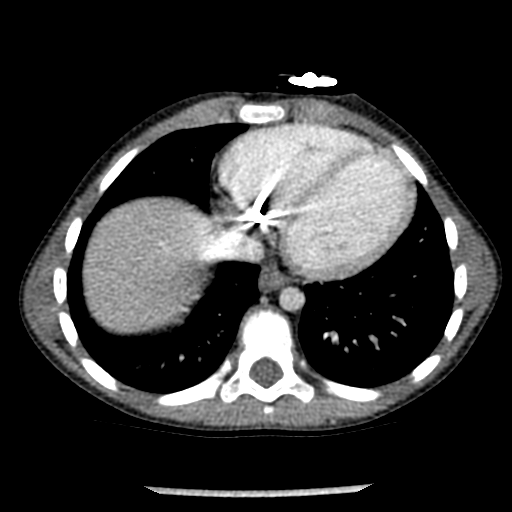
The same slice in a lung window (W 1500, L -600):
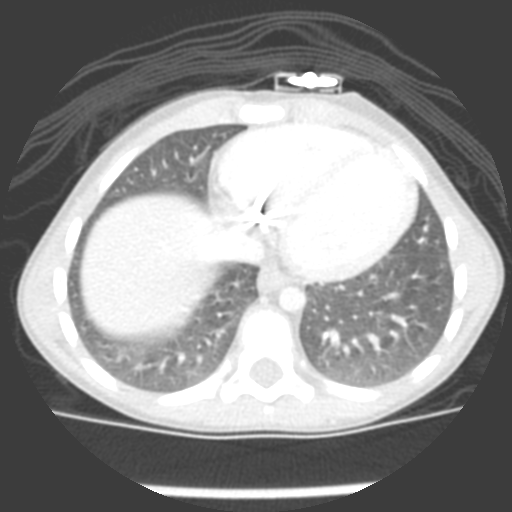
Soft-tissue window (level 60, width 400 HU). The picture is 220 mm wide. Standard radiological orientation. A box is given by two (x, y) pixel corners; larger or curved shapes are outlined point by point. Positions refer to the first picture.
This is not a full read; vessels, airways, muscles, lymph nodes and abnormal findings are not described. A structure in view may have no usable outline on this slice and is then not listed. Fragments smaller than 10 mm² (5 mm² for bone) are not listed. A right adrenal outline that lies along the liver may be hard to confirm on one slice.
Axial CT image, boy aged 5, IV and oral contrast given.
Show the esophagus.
At (259, 268)-(285, 292).
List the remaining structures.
- Right lung: outline (226, 122) (242, 123) (246, 129) (218, 158) (203, 210) (172, 199) (132, 201) (114, 209) (98, 224) (87, 247) (83, 273) (89, 307) (104, 326) (125, 333) (148, 331) (174, 321) (186, 310) (216, 262) (245, 261) (260, 268) (259, 299) (243, 318) (235, 344) (220, 366) (204, 380) (179, 391) (139, 391) (114, 378) (82, 345) (68, 308) (68, 266) (87, 215) (103, 192) (142, 150) (177, 129)
- Liver: outline (160, 197) (187, 202) (216, 222) (218, 243) (212, 272) (186, 316) (179, 322) (142, 333) (106, 330) (94, 320) (83, 287) (84, 263) (94, 229) (104, 215) (122, 204)
- Heart: outline (294, 123) (326, 126) (370, 140) (396, 157) (414, 183) (413, 211) (403, 229) (369, 263) (340, 278) (313, 279) (297, 272) (284, 258) (273, 229) (232, 215) (223, 208) (218, 196) (215, 165) (230, 144) (252, 130)
- Spinal canal: (252, 360)-(281, 385)
- Left lung: outline (420, 189) (426, 193) (441, 220) (453, 275) (453, 301) (443, 333) (419, 363) (394, 380) (359, 386) (333, 379) (309, 362) (299, 340) (298, 327) (306, 303) (305, 288) (314, 283) (350, 278) (378, 261) (410, 224)
- Skeleton: (53, 268)-(66, 303); (59, 312)-(77, 345); (65, 218)-(81, 252); (82, 359)-(115, 389); outline (134, 149) (136, 149) (136, 152) (131, 159) (115, 178) (103, 190) (101, 190) (100, 184) (105, 175) (120, 158); outline (226, 361) (229, 362) (230, 367) (218, 378) (220, 383) (212, 397) (206, 397) (193, 402) (179, 405) (165, 405) (159, 402) (159, 399) (163, 396) (193, 387) (217, 374) (221, 370); outline (262, 311) (277, 314) (285, 320) (291, 340) (292, 369) (303, 383) (313, 389) (309, 401) (304, 402) (290, 393) (283, 393) (271, 401) (263, 401) (249, 393) (241, 393) (229, 402) (222, 399) (220, 394) (222, 386) (237, 371) (240, 355) (245, 349) (244, 328) (252, 316) with a hole (265, 355) (275, 360) (284, 373) (281, 379) (266, 389) (248, 375) (252, 363); (240, 105)-(283, 123); (264, 407)-(271, 412); outline (327, 382) (333, 382) (345, 386) (371, 390) (376, 392) (378, 395) (374, 399) (367, 401) (349, 400) (329, 391) (329, 386); outline (395, 145) (408, 153) (421, 168) (425, 175) (425, 184) (422, 183) (407, 169) (395, 152) (393, 147); (412, 355)-(439, 381); (445, 218)-(457, 249); (445, 309)-(462, 340); (454, 265)-(466, 298)
- Outer skin contour: outline (270, 89) (283, 94) (334, 94) (343, 90) (371, 103) (408, 131) (433, 159) (491, 240) (501, 267) (501, 284) (495, 304) (466, 354) (441, 381) (401, 408) (373, 421) (325, 431) (200, 431) (132, 417) (78, 386) (36, 346) (26, 330) (19, 306) (20, 285) (26, 267) (88, 170) (138, 122) (195, 94)